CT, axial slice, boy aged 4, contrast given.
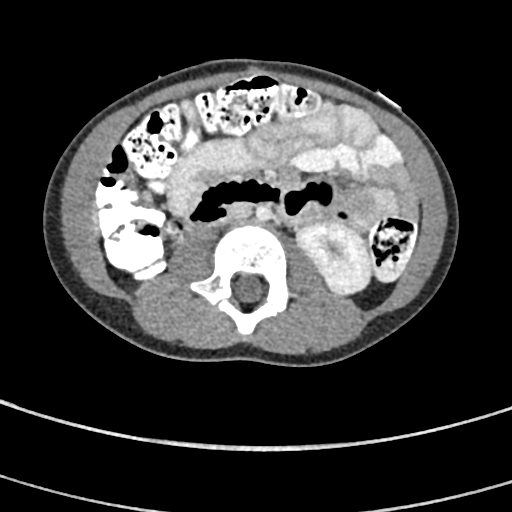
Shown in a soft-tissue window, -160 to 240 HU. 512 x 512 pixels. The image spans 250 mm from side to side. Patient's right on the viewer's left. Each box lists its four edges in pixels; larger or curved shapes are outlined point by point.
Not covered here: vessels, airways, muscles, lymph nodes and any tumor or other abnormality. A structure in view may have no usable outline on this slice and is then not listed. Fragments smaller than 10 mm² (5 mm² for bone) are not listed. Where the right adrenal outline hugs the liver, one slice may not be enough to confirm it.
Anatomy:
- Large intestine: outline (169, 103) (175, 103) (179, 109) (183, 137) (171, 142) (177, 158) (165, 180) (165, 203) (170, 213) (186, 224) (188, 232) (179, 240) (167, 239) (163, 243) (165, 268) (139, 281) (128, 270) (111, 264) (106, 257) (95, 204) (96, 188) (104, 164) (115, 146) (149, 110); outline (255, 73) (269, 74) (285, 83) (307, 88) (321, 97) (321, 103) (315, 111) (307, 115) (296, 118) (274, 116) (239, 135) (207, 133) (195, 96) (203, 91) (214, 92) (239, 78); outline (386, 215) (394, 215) (412, 220) (417, 225) (417, 238) (409, 259) (401, 275) (396, 280) (388, 283) (380, 280) (376, 275) (369, 248) (369, 235) (373, 225); about 43.8 cm² on this slice
- Small intestine: outline (186, 97) (193, 103) (203, 132) (220, 138) (243, 137) (273, 119) (291, 121) (311, 116) (327, 99) (360, 106) (395, 144) (416, 194) (417, 220) (397, 213) (383, 214) (372, 222) (366, 236) (343, 222) (329, 219) (290, 227) (281, 214) (284, 188) (253, 174) (229, 175) (209, 181) (195, 194) (183, 216) (174, 214) (167, 201) (167, 180) (179, 159) (174, 144) (185, 138) (179, 102); about 47.6 cm² on this slice
- Duodenum: outline (236, 177) (257, 177) (279, 186) (282, 189) (279, 207) (240, 203) (229, 210) (228, 219) (221, 225) (200, 227) (187, 222) (186, 216) (194, 200) (205, 187) (218, 180); about 7.1 cm² on this slice
- Left kidney: outline (317, 222) (342, 224) (361, 236) (370, 261) (370, 278) (363, 288) (353, 293) (337, 294) (327, 284) (312, 259) (299, 247) (295, 237) (297, 231); about 9.0 cm² on this slice
- Skeleton: outline (248, 225) (267, 230) (280, 243) (285, 258) (288, 294) (284, 309) (261, 319) (250, 333) (243, 334) (232, 317) (218, 307) (218, 301) (212, 304) (190, 286) (213, 274) (216, 248) (225, 235) (235, 228) with a hole (238, 270) (262, 273) (269, 282) (267, 302) (250, 314) (239, 312) (226, 300) (231, 293) (229, 279)
- Outer skin contour: outline (225, 58) (312, 66) (383, 94) (424, 132) (451, 179) (457, 202) (457, 241) (443, 281) (430, 300) (405, 324) (345, 359) (324, 365) (295, 367) (253, 361) (187, 361) (152, 353) (116, 335) (84, 311) (63, 287) (48, 257) (43, 227) (46, 191) (58, 160) (76, 134) (108, 105) (144, 84) (203, 61)